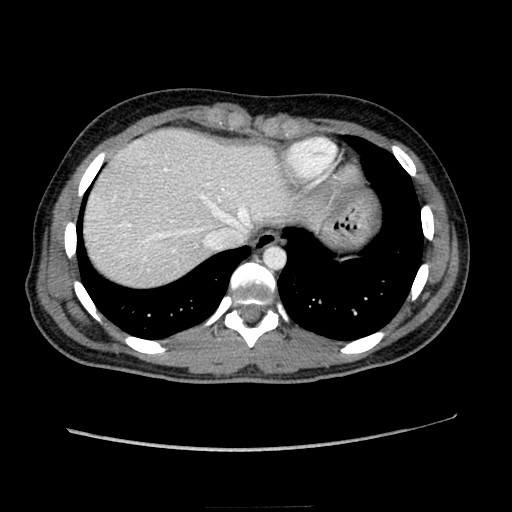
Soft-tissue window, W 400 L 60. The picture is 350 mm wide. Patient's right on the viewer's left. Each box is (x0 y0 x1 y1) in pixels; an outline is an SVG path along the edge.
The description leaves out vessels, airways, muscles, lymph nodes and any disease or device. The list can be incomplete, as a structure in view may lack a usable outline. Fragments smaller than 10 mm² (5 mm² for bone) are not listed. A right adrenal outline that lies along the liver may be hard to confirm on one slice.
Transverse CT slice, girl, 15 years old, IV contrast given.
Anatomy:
The right lung is at outline M79 240L97 276L111 286L127 290L163 288L227 250L247 247L249 253L237 262L217 306L204 319L182 329L173 328L162 337H141L105 315L90 296L78 262Z. Liver at outline M165 128L187 130L223 144L268 146L275 152L279 178L293 200L308 205H330L332 209L317 232L298 222L264 226L252 220L245 206L238 207L236 216H233L199 193L198 198L210 213L225 224L211 229L203 237L204 248L213 253L161 285L133 287L113 281L95 268L86 251L84 215L88 199L103 169L116 153L134 140Z. The vertebral canal is at (242 305 259 321). The esophagus is at (251 232 278 252). The left lung is at outline M347 136L361 138L388 152L407 173L419 207L422 237L417 270L392 317L366 335L339 339L295 321L284 306L278 281L288 263L286 247L290 239L285 234L290 230L308 234L328 254L329 260L340 265L348 260H365L366 251L382 233L384 203L366 175L362 155L346 140Z with a hole M351 307L358 311L355 317L349 311Z. The heart is at outline M314 135L328 137L344 145L354 155L359 166V181L356 188L340 201H300L290 195L282 181L278 166L282 149L294 140Z. Stomach at (321 191 378 246). Bone at (64 223 76 256); outline M75 282L80 283L86 291L94 305L95 312L99 318L98 320L85 308L80 301L75 292Z; outline M101 153H103L104 158L99 169L89 185L82 194L79 195V183L84 172L93 160Z; (126 337 164 354); outline M226 297H229L231 300L229 306L215 321L207 325V322L217 311L223 299Z; outline M234 310L242 320L243 325L247 328L257 327L270 310L277 314L278 322L273 329L264 332L250 347L237 330L232 329L225 324L226 315Z; (231 262 275 290); (238 299 263 304); (278 305 287 319); outline M379 332L383 335L380 340L368 350L355 354H347L342 352L341 350L349 343Z; outline M393 146L398 147L413 162L415 166L414 175L410 174L402 166L393 152Z; outline M425 264L428 267V276L418 295L414 299H412V285L418 270L421 266Z; (421 206 434 239). Body surface (skin): outline M172 88H205L260 96L341 94L382 106L412 127L445 169L463 211L469 241L465 287L453 315L441 331L419 350L393 363L306 383H182L85 365L57 350L37 327L25 286L32 257L34 220L42 196L74 140L97 116L129 98Z.